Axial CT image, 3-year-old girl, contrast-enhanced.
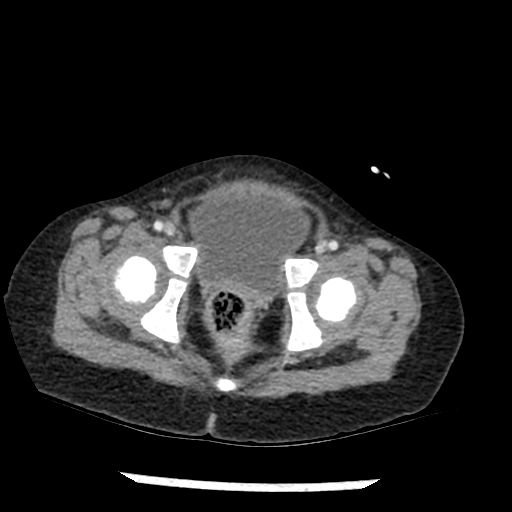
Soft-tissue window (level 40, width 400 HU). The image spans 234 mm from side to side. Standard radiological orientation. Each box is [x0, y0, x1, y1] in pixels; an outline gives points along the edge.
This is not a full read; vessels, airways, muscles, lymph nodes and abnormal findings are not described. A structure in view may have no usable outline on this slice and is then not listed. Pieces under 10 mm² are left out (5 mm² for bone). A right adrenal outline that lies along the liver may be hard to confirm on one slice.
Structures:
The right femoral head is at [114, 256, 155, 304]. Urinary bladder: outline 241,191 261,192 283,199 304,211 309,220 305,238 283,258 279,290 271,296 237,283 204,282 198,276 196,215 213,199. The rectum is at outline 220,288 234,288 243,292 248,297 253,311 250,344 242,357 232,364 227,364 214,348 203,315 203,305 206,298 211,292. The left femoral head is at [316, 277, 356, 321]. The other bones are at outline 172,278 185,283 185,288 176,308 175,320 178,333 178,340 176,342 168,341 158,337 148,331 141,324 141,319 143,316 150,311 164,296 168,288 169,281; [163, 246, 197, 277]; [218, 379, 234, 390]; [285, 258, 317, 287]; [288, 292, 322, 350]. The skin surface is at outline 230,155 265,156 301,169 369,220 426,253 448,274 461,302 463,334 446,377 423,408 387,423 324,441 285,446 244,445 179,437 123,423 66,405 37,385 20,353 4,304 12,272 34,237 54,218 74,207 123,194 187,165.